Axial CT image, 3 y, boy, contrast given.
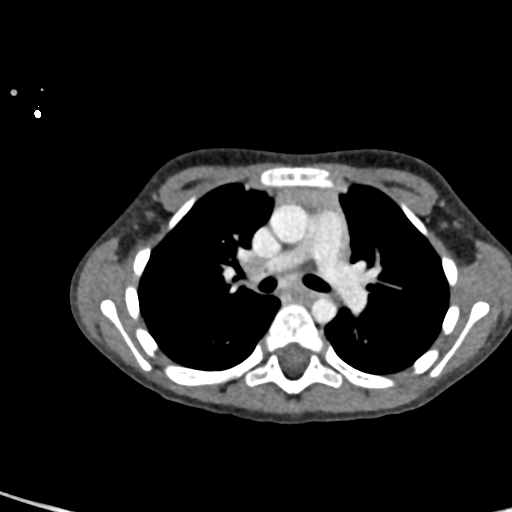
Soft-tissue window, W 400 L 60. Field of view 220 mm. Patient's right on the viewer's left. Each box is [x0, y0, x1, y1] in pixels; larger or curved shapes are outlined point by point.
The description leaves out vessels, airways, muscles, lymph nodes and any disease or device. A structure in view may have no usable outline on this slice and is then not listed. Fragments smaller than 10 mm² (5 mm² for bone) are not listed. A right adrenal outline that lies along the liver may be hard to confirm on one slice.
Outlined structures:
[{"structure": "right lung", "location": ["outline 228,184 238,184 245,192 262,192 272,205 266,220 251,235 248,246 240,244 239,233 231,234 235,251 225,262 218,262 219,273 228,287 227,293 234,295 239,291 250,291 272,296 279,305 245,358 223,369 198,369 174,360 158,344 140,309 138,290 154,250 197,202"]},
{"structure": "thymus", "location": ["[276, 188, 333, 209]"]},
{"structure": "spinal canal", "location": ["[280, 344, 308, 376]"]},
{"structure": "esophagus", "location": ["[292, 287, 315, 305]"]},
{"structure": "left lung", "location": ["outline 353,186 368,186 379,191 402,212 436,254 447,283 447,308 437,334 418,357 396,371 371,373 348,363 336,352 326,334 326,327 343,309 354,319 359,318 368,306 371,288 377,284 403,289 401,285 380,278 384,266 376,240 373,242 371,264 363,258 352,258 350,228 341,197"]},
{"structure": "bones", "location": ["outline 104,300 110,300 113,303 117,317 124,332 138,353 149,364 150,368 148,370 145,370 140,365 120,330 101,310 100,306", "[125, 287, 138, 318]", "[133, 248, 149, 274]", "[136, 329, 156, 355]", "outline 258,345 260,347 262,356 256,364 238,376 234,375 219,382 197,385 180,384 171,379 166,373 166,369 169,366 188,368 204,372 220,372 228,370 247,359", "outline 192,198 193,202 191,206 171,227 170,222 172,218 184,204", "outline 272,356 276,357 279,368 287,380 295,381 300,379 310,364 312,356 315,356 324,368 338,374 341,377 341,382 337,387 335,387 326,383 315,381 308,384 298,392 290,393 274,381 265,381 255,385 249,385 246,382 246,376 258,368 263,368", "[263, 168, 331, 186]", "[267, 305, 321, 351]", "outline 329,347 331,347 335,354 343,362 352,368 365,374 379,376 390,380 392,384 387,387 374,388 365,387 353,383 327,361 326,352", "outline 403,205 423,225 426,231 425,233 422,232 407,216 402,207", "[414, 350, 437, 373]", "outline 480,301 485,302 488,305 488,311 471,325 440,372 437,375 432,376 430,374 431,372 450,351 460,337 468,322 473,306", "[442, 257, 457, 284]", "[443, 306, 458, 333]"]},
{"structure": "skin surface", "location": ["outline 213,147 292,153 383,149 404,153 427,163 448,182 483,224 510,246 510,338 473,370 426,403 400,413 367,419 302,424 261,422 190,407 143,386 105,357 78,326 70,304 72,278 91,245 161,166 186,152"]}]